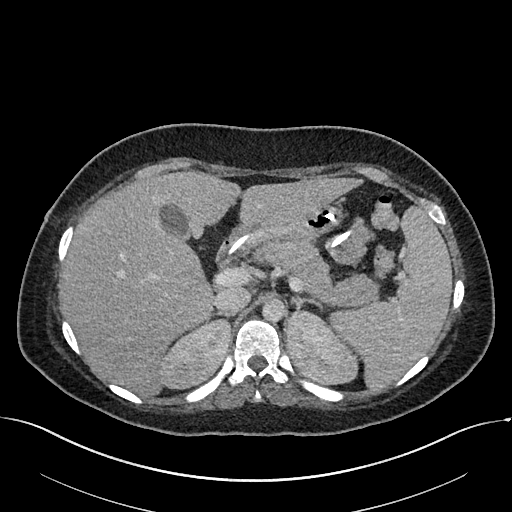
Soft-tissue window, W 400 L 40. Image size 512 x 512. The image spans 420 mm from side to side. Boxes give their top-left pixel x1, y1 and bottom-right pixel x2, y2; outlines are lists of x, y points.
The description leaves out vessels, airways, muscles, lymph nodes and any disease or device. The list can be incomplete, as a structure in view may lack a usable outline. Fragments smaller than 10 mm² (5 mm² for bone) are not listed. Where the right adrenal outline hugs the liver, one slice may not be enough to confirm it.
Pediatric CT, axial slice, boy aged 15, with contrast.
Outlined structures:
[{"structure": "spinal canal", "location": ["x1=248 y1=356 x2=268 y2=371"]},
{"structure": "liver", "location": ["outline [176, 172, 211, 176, 235, 184, 240, 190, 214, 225, 203, 226, 199, 238, 193, 235, 190, 215, 176, 202, 166, 200, 156, 208, 159, 227, 187, 245, 198, 257, 211, 287, 212, 311, 208, 318, 182, 332, 170, 343, 158, 367, 160, 392, 142, 397, 101, 379, 83, 357, 76, 335, 62, 311, 61, 273, 76, 228, 96, 202, 123, 186]", "outline [324, 179, 362, 179, 363, 182, 310, 216, 293, 223, 252, 225, 240, 220, 242, 200, 250, 187]"]},
{"structure": "gallbladder", "location": ["x1=158 y1=202 x2=190 y2=239"]},
{"structure": "spleen", "location": ["outline [412, 205, 430, 219, 446, 246, 451, 265, 450, 300, 441, 329, 428, 352, 393, 385, 370, 389, 364, 380, 363, 359, 336, 334, 329, 317, 340, 310, 354, 311, 376, 302, 398, 300, 396, 291, 409, 277, 404, 269, 407, 243, 400, 226, 404, 212]"]},
{"structure": "stomach", "location": ["outline [328, 205, 337, 206, 343, 210, 344, 222, 337, 228, 317, 238, 314, 246, 318, 251, 304, 240, 286, 238, 262, 244, 255, 249, 251, 257, 246, 257, 243, 247, 230, 237, 232, 229, 238, 224, 258, 227, 288, 226, 308, 219]"]},
{"structure": "pancreas", "location": ["outline [283, 240, 298, 240, 309, 245, 327, 264, 333, 282, 357, 275, 375, 282, 379, 289, 379, 297, 364, 305, 332, 305, 313, 296, 305, 289, 303, 281, 293, 271, 284, 265, 263, 262, 255, 257, 256, 250, 261, 246]"]},
{"structure": "duodenum", "location": ["x1=213 y1=284 x2=223 y2=293", "x1=215 y1=239 x2=243 y2=270"]},
{"structure": "small intestine", "location": ["outline [355, 216, 360, 216, 365, 219, 378, 236, 377, 240, 367, 244, 367, 252, 357, 268, 354, 268, 351, 265, 339, 265, 336, 263, 329, 255, 323, 244, 326, 238, 346, 230, 352, 223]"]},
{"structure": "large intestine", "location": ["x1=199 y1=238 x2=209 y2=249", "x1=370 y1=192 x2=398 y2=232", "x1=373 y1=244 x2=395 y2=279"]},
{"structure": "right adrenal gland", "location": ["x1=212 y1=310 x2=229 y2=316"]},
{"structure": "left adrenal gland", "location": ["outline [307, 298, 318, 301, 321, 304, 323, 311, 321, 312, 319, 308, 312, 302, 303, 302, 301, 307, 296, 309, 295, 304, 298, 301]"]},
{"structure": "right kidney", "location": ["outline [217, 319, 227, 320, 231, 331, 226, 353, 218, 368, 206, 380, 193, 387, 186, 389, 167, 387, 162, 382, 160, 373, 166, 354, 185, 335]"]},
{"structure": "left kidney", "location": ["outline [302, 310, 319, 317, 354, 353, 358, 362, 358, 371, 354, 379, 339, 384, 322, 384, 304, 377, 297, 371, 288, 352, 286, 331, 290, 314]"]},
{"structure": "bones", "location": ["outline [69, 228, 71, 228, 72, 232, 71, 239, 65, 255, 61, 259, 59, 253, 60, 241, 64, 233]", "outline [64, 322, 67, 323, 74, 335, 78, 352, 72, 348, 64, 336, 62, 330]", "outline [111, 385, 127, 390, 137, 397, 140, 401, 135, 402, 118, 395, 110, 388]", "outline [228, 357, 230, 358, 233, 364, 231, 369, 223, 375, 217, 386, 207, 395, 198, 400, 188, 400, 187, 397, 189, 394, 211, 381, 219, 373, 223, 367, 226, 358]", "outline [253, 320, 268, 324, 277, 334, 279, 354, 275, 362, 275, 367, 285, 374, 287, 378, 282, 382, 276, 381, 269, 373, 265, 373, 262, 376, 259, 374, 268, 366, 268, 361, 262, 354, 252, 354, 247, 359, 246, 364, 255, 375, 248, 374, 241, 381, 235, 383, 230, 381, 230, 378, 236, 370, 237, 362, 234, 357, 234, 351, 238, 332, 244, 324]", "x1=280 y1=356 x2=291 y2=370", "outline [304, 382, 309, 382, 320, 387, 337, 392, 341, 395, 341, 397, 334, 401, 321, 398, 307, 389, 304, 385]", "outline [423, 357, 427, 358, 425, 365, 417, 373, 399, 384, 398, 382]", "x1=429 y1=206 x2=444 y2=223", "x1=454 y1=281 x2=463 y2=307"]},
{"structure": "skin surface", "location": ["outline [186, 122, 246, 128, 348, 126, 382, 134, 424, 158, 453, 187, 471, 215, 491, 271, 495, 300, 493, 332, 483, 356, 469, 374, 418, 409, 382, 423, 342, 433, 308, 437, 183, 437, 143, 429, 109, 417, 71, 397, 40, 373, 22, 353, 16, 333, 16, 315, 28, 257, 46, 213, 78, 171, 105, 148, 145, 130]"]}]